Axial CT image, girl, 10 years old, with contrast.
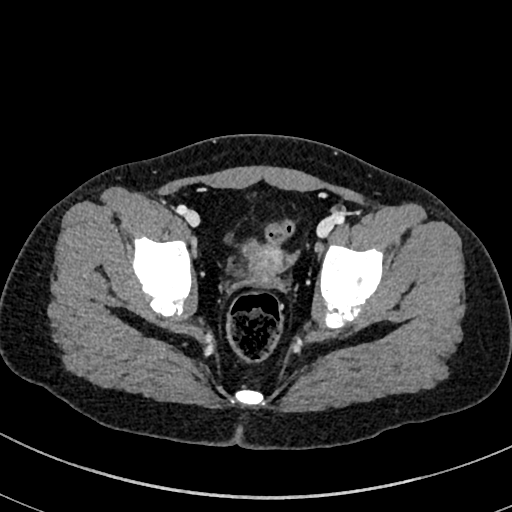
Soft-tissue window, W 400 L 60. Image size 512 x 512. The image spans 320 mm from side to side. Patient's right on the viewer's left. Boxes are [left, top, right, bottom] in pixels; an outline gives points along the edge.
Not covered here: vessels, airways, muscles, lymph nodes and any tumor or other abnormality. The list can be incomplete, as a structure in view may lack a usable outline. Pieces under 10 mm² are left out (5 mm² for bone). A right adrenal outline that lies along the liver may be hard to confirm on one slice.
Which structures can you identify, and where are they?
[{"structure": "large intestine", "location": ["[263, 218, 297, 244]"]},
{"structure": "rectum", "location": ["outline 252,290 268,291 278,298 282,321 281,331 274,348 267,357 257,362 248,362 238,356 226,335 226,318 231,302 240,293"]},
{"structure": "uterus and cervix", "location": ["outline 248,237 255,238 264,244 277,246 287,254 299,250 297,259 293,265 275,274 278,278 290,279 292,281 291,288 287,293 274,287 241,287 228,293 227,289 232,284 248,276 248,260 240,252 238,247 239,243"]},
{"structure": "skeleton", "location": ["outline 143,237 154,242 180,241 185,245 189,257 191,284 179,313 164,315 155,311 151,306 152,297 142,288 133,264 135,241", "[236, 390, 261, 403]", "outline 332,246 342,246 358,252 375,249 381,253 381,276 375,290 358,306 357,314 352,319 345,320 338,327 330,327 326,323 329,310 320,286 324,259"]},
{"structure": "outer skin contour", "location": ["outline 232,134 294,136 343,150 424,188 473,232 489,254 510,300 510,368 489,395 456,413 399,427 349,445 297,450 209,447 104,427 22,378 1,361 1,285 26,239 53,206 110,168"]}]